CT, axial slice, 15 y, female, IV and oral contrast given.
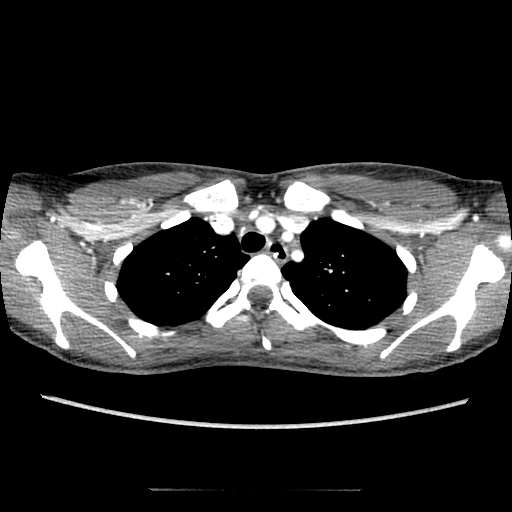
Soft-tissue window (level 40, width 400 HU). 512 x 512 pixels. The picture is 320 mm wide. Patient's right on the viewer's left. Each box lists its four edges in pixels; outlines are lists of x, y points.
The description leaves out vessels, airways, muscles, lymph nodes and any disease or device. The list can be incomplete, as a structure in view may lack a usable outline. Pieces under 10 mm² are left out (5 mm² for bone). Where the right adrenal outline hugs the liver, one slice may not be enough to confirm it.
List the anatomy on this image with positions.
[{"structure": "right lung", "location": ["outline (192, 216) (200, 216) (220, 234) (234, 236) (236, 246) (245, 254) (247, 261) (228, 288) (199, 319) (174, 327) (144, 321) (129, 311) (119, 297) (116, 276) (120, 265) (145, 236) (180, 224)"]},
{"structure": "vertebral canal", "location": ["left=248, top=284, right=270, bottom=308"]},
{"structure": "esophagus", "location": ["left=266, top=239, right=287, bottom=261"]},
{"structure": "left lung", "location": ["outline (322, 219) (367, 234) (389, 248) (403, 265) (405, 296) (397, 307) (374, 323) (355, 328) (325, 321) (301, 300) (282, 273) (289, 262) (299, 264) (304, 260) (302, 233) (312, 222) with a hole (328, 263) (334, 270) (331, 274) (323, 269)"]},
{"structure": "bone", "location": ["outline (35, 241) (41, 242) (47, 249) (53, 269) (68, 298) (83, 312) (100, 322) (129, 346) (133, 350) (134, 355) (130, 355) (105, 329) (67, 310) (61, 314) (59, 326) (68, 344) (66, 347) (62, 347) (56, 342) (56, 328) (40, 303) (40, 296) (43, 291) (42, 283) (35, 276) (23, 275) (16, 268) (16, 259) (20, 252)", "left=104, top=282, right=116, bottom=301", "left=114, top=243, right=131, bottom=263", "left=129, top=319, right=157, bottom=336", "outline (181, 211) (187, 211) (189, 213) (189, 216) (184, 221) (170, 227) (163, 227) (163, 222) (171, 218) (177, 212)", "left=185, top=180, right=237, bottom=212", "outline (260, 254) (268, 256) (278, 268) (280, 279) (277, 286) (280, 287) (287, 283) (291, 292) (320, 323) (302, 329) (295, 328) (276, 310) (270, 309) (273, 292) (270, 287) (263, 284) (253, 285) (246, 294) (249, 307) (241, 309) (221, 326) (215, 327) (207, 320) (207, 315) (214, 303) (233, 282) (242, 283) (243, 268) (253, 257)", "left=262, top=338, right=270, bottom=348", "left=284, top=182, right=328, bottom=211", "outline (336, 210) (342, 210) (348, 215) (356, 218) (361, 223) (361, 226) (355, 227) (336, 220) (332, 215) (333, 212)", "left=332, top=328, right=384, bottom=345", "outline (480, 244) (501, 261) (504, 271) (497, 281) (483, 281) (477, 285) (474, 294) (475, 308) (460, 333) (458, 347) (453, 350) (448, 349) (456, 333) (456, 320) (453, 316) (446, 314) (414, 329) (383, 357) (381, 354) (385, 349) (420, 320) (441, 307) (455, 293) (469, 265) (474, 248)", "outline (398, 246) (404, 248) (413, 257) (415, 261) (415, 269) (413, 271) (411, 271) (406, 266) (398, 255) (396, 250)", "left=404, top=293, right=416, bottom=313"]},
{"structure": "body surface (skin)", "location": ["outline (126, 162) (180, 162) (256, 173) (338, 162) (387, 162) (490, 180) (499, 186) (503, 194) (510, 213) (511, 231) (510, 298) (497, 337) (484, 351) (461, 363) (433, 373) (395, 379) (349, 379) (244, 365) (201, 367) (157, 375) (127, 375) (66, 363) (23, 340) (10, 324) (1, 298) (1, 213) (10, 186) (20, 174) (69, 174)"]}]